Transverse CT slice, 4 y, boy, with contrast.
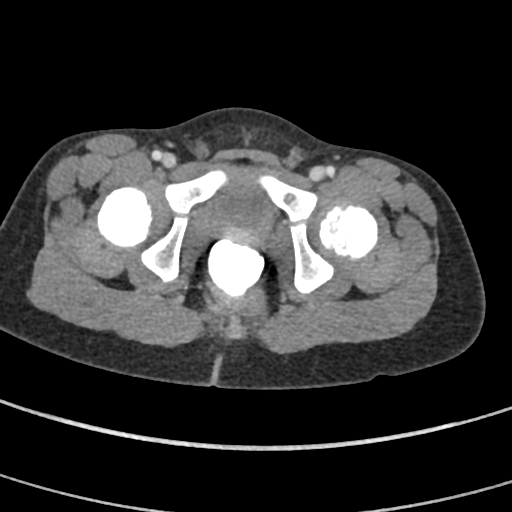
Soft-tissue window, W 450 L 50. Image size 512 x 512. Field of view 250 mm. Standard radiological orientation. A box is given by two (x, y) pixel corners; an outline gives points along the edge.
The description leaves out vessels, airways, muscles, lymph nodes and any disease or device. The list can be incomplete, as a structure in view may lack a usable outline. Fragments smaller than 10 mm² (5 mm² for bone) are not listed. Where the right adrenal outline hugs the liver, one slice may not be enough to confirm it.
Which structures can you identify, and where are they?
| Label | Position |
|---|---|
| Bladder | outline (237, 177) (246, 177) (257, 181) (270, 202) (273, 210) (273, 221) (270, 228) (263, 234) (257, 234) (245, 227) (220, 223) (211, 214) (210, 204) (214, 196) (233, 178); area 6.3 cm² |
| Rectum | (208, 239)-(264, 295); area 5.5 cm² |
| Head of the right femur | outline (123, 188) (132, 188) (146, 195) (155, 213) (155, 224) (150, 234) (142, 241) (125, 245) (108, 240) (98, 226) (98, 215) (103, 203) (114, 191); area 6.3 cm² |
| Head of the left femur | outline (342, 203) (349, 203) (362, 208) (370, 214) (375, 223) (375, 245) (368, 253) (358, 258) (337, 257) (320, 240) (322, 220) (336, 206); area 6.0 cm² |
| Remaining bones | outline (176, 217) (187, 218) (187, 223) (179, 249) (178, 273) (172, 280) (165, 282) (143, 263) (141, 260) (141, 255) (145, 250) (167, 235); outline (217, 170) (224, 173) (226, 180) (211, 196) (203, 201) (193, 204) (187, 213) (178, 213) (172, 209) (165, 196) (165, 190) (167, 186) (190, 181) (211, 171); outline (262, 176) (274, 177) (292, 187) (314, 194) (317, 199) (310, 214) (305, 219) (294, 222) (291, 221) (287, 212) (272, 200) (267, 190) (260, 182) (259, 180); outline (302, 222) (305, 224) (305, 235) (310, 248) (333, 268) (332, 275) (329, 279) (307, 293) (299, 291) (294, 284) (295, 253) (290, 229) (291, 226) (295, 226) |
| Body surface (skin) | outline (222, 108) (252, 108) (269, 112) (327, 142) (388, 154) (432, 177) (447, 194) (461, 219) (483, 283) (484, 317) (473, 342) (459, 355) (434, 367) (382, 377) (356, 386) (323, 391) (247, 393) (173, 387) (117, 377) (68, 363) (2, 334) (1, 215) (42, 154) (62, 138) (79, 132) (164, 127) |